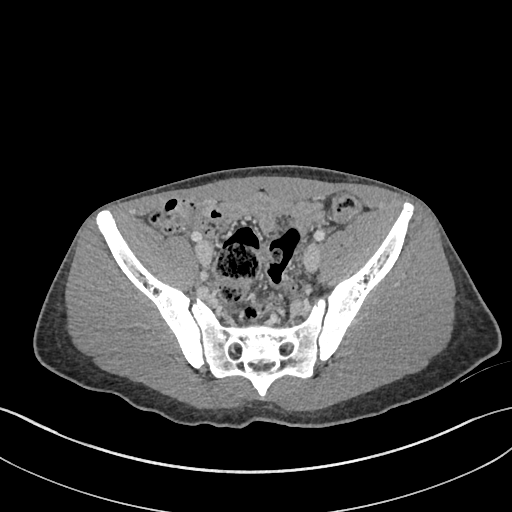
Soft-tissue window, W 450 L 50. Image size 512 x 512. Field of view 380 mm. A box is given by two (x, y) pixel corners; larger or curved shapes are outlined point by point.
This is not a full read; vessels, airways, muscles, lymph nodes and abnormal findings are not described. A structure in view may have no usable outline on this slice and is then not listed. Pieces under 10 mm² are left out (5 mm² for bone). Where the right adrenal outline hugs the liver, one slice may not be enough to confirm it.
Axial CT, 15-year-old boy, with contrast.
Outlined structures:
- Small intestine: outline (259, 190) (287, 202) (318, 200) (325, 206) (326, 222) (320, 227) (303, 233) (290, 224) (285, 216) (280, 216) (276, 220) (275, 230) (268, 236) (263, 234) (251, 215) (241, 218) (212, 237) (207, 237) (188, 227) (198, 214) (198, 204) (202, 200) (236, 202) (250, 197)
- Large intestine: (148, 197)-(197, 235); outline (242, 225) (251, 226) (264, 241) (287, 226) (295, 227) (301, 235) (282, 284) (265, 312) (252, 321) (240, 321) (230, 314) (218, 299) (209, 278) (219, 245); (331, 192)-(363, 224)
- Bones: outline (406, 202) (413, 209) (397, 259) (368, 292) (335, 351) (327, 359) (320, 359) (318, 334) (311, 375) (284, 374) (276, 378) (262, 396) (247, 377) (217, 377) (211, 371) (204, 353) (201, 329) (199, 342) (203, 363) (196, 368) (186, 359) (157, 306) (118, 265) (96, 221) (97, 215) (107, 210) (138, 261) (155, 278) (178, 289) (189, 299) (187, 308) (190, 313) (199, 298) (224, 328) (266, 326) (280, 329) (303, 323) (321, 299) (325, 303) (321, 318) (321, 325) (324, 325) (328, 297) (341, 281) (356, 273) (375, 253) with a hole (234, 341) (242, 347) (242, 354) (237, 360) (231, 359) (227, 353) (228, 346) with a hole (286, 341) (290, 341) (294, 349) (282, 356) (279, 346) with a hole (260, 360) (275, 364) (266, 372) (255, 372) (247, 364)
- Skin surface: outline (257, 166) (310, 166) (336, 170) (383, 182) (419, 199) (438, 220) (497, 323) (500, 343) (496, 353) (469, 374) (432, 395) (375, 417) (319, 429) (288, 427) (267, 421) (231, 428) (178, 423) (140, 409) (112, 393) (78, 385) (40, 362) (34, 350) (34, 332) (42, 305) (72, 241) (93, 212) (121, 198) (194, 176)